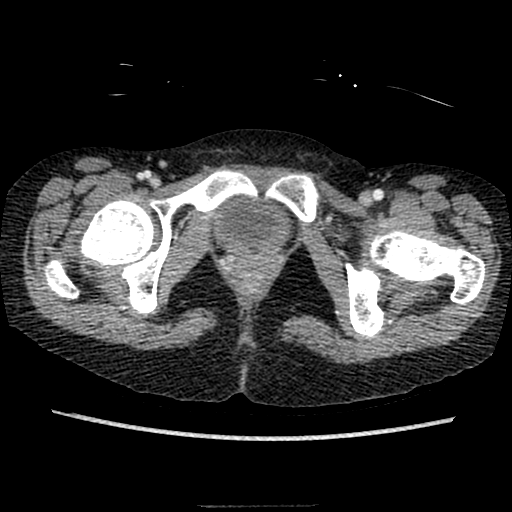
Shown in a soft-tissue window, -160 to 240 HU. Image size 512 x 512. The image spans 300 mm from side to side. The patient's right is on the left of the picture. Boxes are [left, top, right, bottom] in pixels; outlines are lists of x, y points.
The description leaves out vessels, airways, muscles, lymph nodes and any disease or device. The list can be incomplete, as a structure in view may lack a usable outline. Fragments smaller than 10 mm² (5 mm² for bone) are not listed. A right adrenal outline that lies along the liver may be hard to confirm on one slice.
Axial CT, female, 12 years old, IV and oral contrast given.
Outlined structures:
| Organ or tissue | Where |
|---|---|
| Urinary bladder | outline 242,197 266,200 286,213 291,222 291,229 288,239 281,246 270,251 245,252 227,250 217,243 214,234 214,219 218,209; about 12.2 cm² on this slice |
| Rectum | [227, 261, 270, 297]; about 4.3 cm² on this slice |
| Right proximal femur | outline 52,260 55,260 57,262 69,280 78,290 78,295 76,298 63,297 55,292 49,285 46,277 46,267; outline 116,200 127,200 145,212 151,222 152,240 148,250 135,260 105,263 87,255 82,248 82,240 96,212; about 14.5 cm² on this slice |
| Left proximal femur | outline 389,231 409,234 440,246 467,252 480,259 484,265 484,276 476,294 467,302 455,302 450,298 455,282 450,273 427,279 409,279 378,263 373,255 374,245; about 14.6 cm² on this slice |
| Other bones | outline 222,171 236,172 248,178 257,192 256,195 244,192 233,193 206,212 200,211 191,202 180,204 169,220 171,237 168,252 158,274 156,306 150,312 139,312 130,302 130,287 122,273 126,266 141,261 160,246 163,236 162,224 158,212 150,204 152,201 164,201 179,195 212,174; [266, 175, 316, 222]; [346, 264, 383, 336] |
| Outer skin contour | outline 240,128 300,134 369,166 387,167 408,162 437,164 470,172 492,184 510,211 511,271 510,299 487,357 478,365 435,383 400,395 358,403 294,409 262,405 241,396 217,403 198,403 131,391 41,347 14,326 1,299 1,211 12,187 29,168 53,154 72,148 110,146 154,151 |